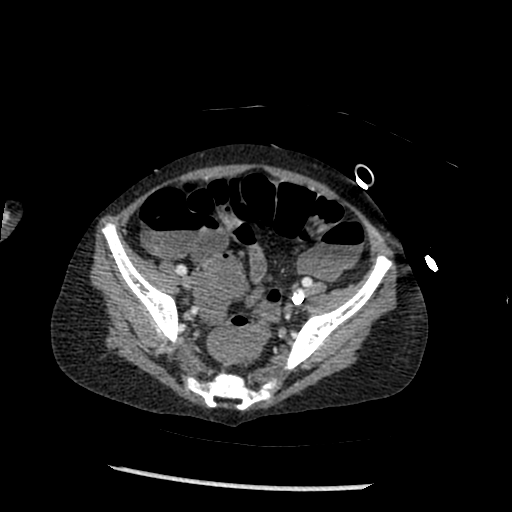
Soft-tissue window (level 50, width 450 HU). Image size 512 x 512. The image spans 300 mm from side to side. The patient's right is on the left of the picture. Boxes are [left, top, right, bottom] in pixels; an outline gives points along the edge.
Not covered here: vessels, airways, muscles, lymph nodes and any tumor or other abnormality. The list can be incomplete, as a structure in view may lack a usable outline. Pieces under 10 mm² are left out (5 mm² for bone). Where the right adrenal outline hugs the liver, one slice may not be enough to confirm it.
Transverse CT slice, 6 y, female, IV and oral contrast given.
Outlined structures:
Large intestine: outline 158,188 178,188 185,194 189,209 212,216 223,226 231,251 241,262 250,288 245,295 229,304 226,319 254,307 271,283 283,289 279,320 271,325 268,340 245,366 221,363 206,350 206,337 215,326 203,323 198,316 191,278 196,262 190,257 175,260 155,257 140,245 138,208; outline 252,172 261,172 276,182 292,182 331,198 344,206 344,220 361,221 366,232 365,245 353,266 332,282 299,274 295,270 298,254 312,243 277,237 243,221 235,213 243,200 241,178. Small intestine at outline 222,177 237,178 241,198 233,206 232,212 240,222 252,228 267,263 267,271 262,279 263,292 260,298 247,308 245,307 245,299 254,289 250,276 249,252 235,240 216,212 204,212 190,207 183,185 188,182 204,182 212,178. Bones: outline 108,224 112,224 115,227 125,254 137,272 150,285 168,295 174,301 178,325 178,331 174,341 167,337 157,326 149,311 123,278 102,231; outline 221,374 236,376 240,378 243,382 243,386 248,391 257,394 260,393 264,385 270,382 273,385 267,389 269,393 269,396 267,398 255,401 243,409 237,407 242,403 242,399 240,397 214,395 212,397 212,400 215,405 210,406 205,402 204,398 200,394 188,387 188,379 192,378 199,385 201,390 208,392 210,390 210,383 214,382 216,378; outline 379,256 385,257 391,264 363,305 335,327 323,342 304,360 292,368 288,368 287,361 292,346 305,323 315,315 329,313 337,309 352,298 368,279. The skin surface is at outline 228,144 268,144 300,152 352,177 369,193 399,240 427,313 427,340 423,355 415,374 402,389 370,401 272,414 237,425 224,425 185,415 145,411 109,399 79,385 61,369 50,339 52,311 72,255 88,227 121,194 155,170 194,152.